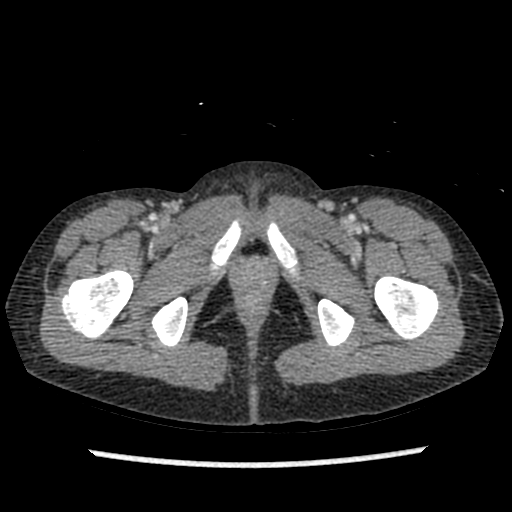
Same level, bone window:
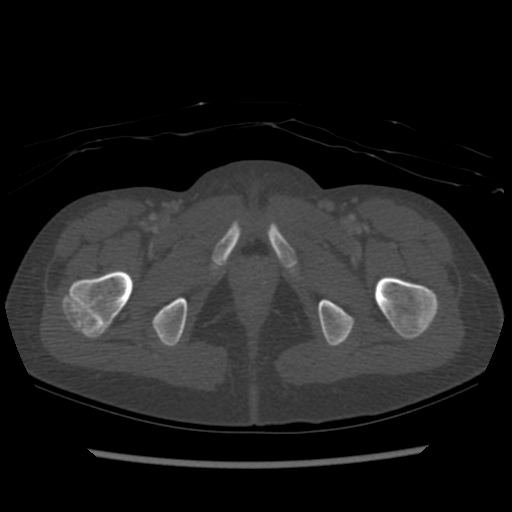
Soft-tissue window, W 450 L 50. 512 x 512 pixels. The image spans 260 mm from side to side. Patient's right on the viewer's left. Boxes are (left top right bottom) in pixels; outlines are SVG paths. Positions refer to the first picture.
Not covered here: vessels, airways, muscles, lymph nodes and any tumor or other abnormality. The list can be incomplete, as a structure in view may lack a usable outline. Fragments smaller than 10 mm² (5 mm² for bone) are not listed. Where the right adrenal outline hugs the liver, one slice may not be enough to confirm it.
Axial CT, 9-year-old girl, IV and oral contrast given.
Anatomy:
- Rectum: (241 291 267 326); 1.9 cm²
- Right proximal femur: outline M114 270H123L129 274L133 283L131 295L105 331L97 337L90 338L71 326L62 311L63 299L72 283L83 279L98 278Z; 8.5 cm²
- Left proximal femur: outline M383 276H394L424 286L430 289L437 298L438 308L434 318L414 339H404L392 326L376 302L374 289L378 280Z; 7.4 cm²
- Other bones: (152 297 187 346); outline M234 221L237 222L240 228V235L237 243L228 256L225 263L214 268L212 256L216 244L223 237Z; outline M271 223H274L277 226L280 233L293 249V255L296 260V263L293 266V271H290L291 269L287 268L282 263L269 242L267 231Z; (317 299 353 346)
- Skin surface: outline M242 161L287 164L328 187L369 185L402 189L419 194L441 207L473 244L499 299L501 324L484 367L451 389L384 413L322 423L248 427L203 425L152 417L71 393L35 376L16 344L6 303L24 256L47 223L71 203L92 194L126 188L180 190L212 170Z